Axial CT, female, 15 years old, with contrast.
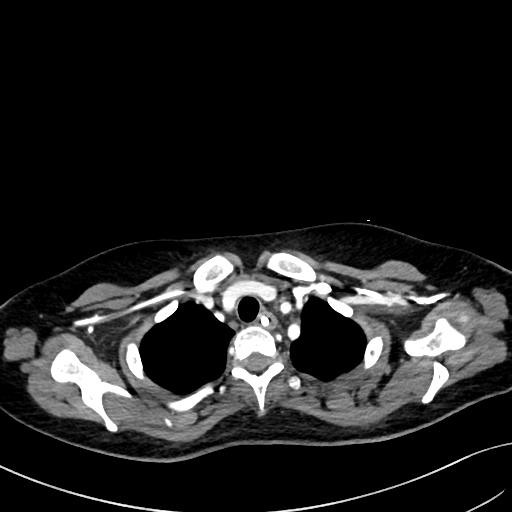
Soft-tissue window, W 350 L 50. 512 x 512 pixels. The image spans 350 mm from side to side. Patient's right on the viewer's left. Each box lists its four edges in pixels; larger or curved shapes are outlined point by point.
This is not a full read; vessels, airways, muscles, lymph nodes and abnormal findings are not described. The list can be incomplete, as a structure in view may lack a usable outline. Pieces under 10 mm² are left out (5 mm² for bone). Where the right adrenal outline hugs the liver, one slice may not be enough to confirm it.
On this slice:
[{"structure": "right lung", "location": ["outline (187, 301) (209, 310) (234, 333) (227, 347) (222, 373) (189, 393) (176, 394) (148, 377) (139, 349) (144, 335)"]},
{"structure": "vertebral canal", "location": ["left=245, top=353, right=269, bottom=370"]},
{"structure": "esophagus", "location": ["left=255, top=310, right=277, bottom=330"]},
{"structure": "left lung", "location": ["outline (312, 297) (322, 299) (336, 312) (353, 320) (366, 337) (361, 361) (347, 373) (329, 381) (298, 370) (290, 359) (290, 345) (300, 334) (302, 308)"]},
{"structure": "bone", "location": ["outline (65, 349) (73, 352) (79, 361) (92, 370) (101, 381) (119, 386) (129, 394) (128, 397) (112, 391) (105, 391) (101, 395) (103, 410) (117, 428) (114, 431) (108, 429) (104, 419) (95, 410) (84, 403) (81, 397) (81, 389) (75, 382) (60, 382) (52, 376) (52, 363) (56, 356)", "left=126, top=344, right=142, bottom=378", "outline (174, 300) (177, 301) (177, 307) (175, 310) (160, 321) (156, 321) (154, 319) (156, 314)", "outline (205, 388) (210, 388) (211, 392) (207, 393) (188, 409) (178, 410) (170, 405) (174, 402) (183, 400)", "left=194, top=256, right=232, bottom=287", "outline (277, 362) (280, 363) (283, 367) (269, 380) (264, 393) (263, 407) (260, 408) (257, 396) (252, 386) (245, 380) (234, 376) (232, 374) (232, 370) (235, 367) (240, 367) (251, 375) (255, 375) (258, 377) (262, 375) (272, 364)", "left=234, top=327, right=275, bottom=360", "left=268, top=253, right=315, bottom=281", "left=289, top=377, right=299, bottom=386", "outline (329, 297) (346, 304) (351, 308) (352, 314) (350, 316) (346, 316) (334, 309) (327, 300)", "left=365, top=337, right=382, bottom=367", "outline (440, 318) (445, 319) (453, 329) (464, 337) (465, 341) (463, 345) (457, 349) (447, 349) (433, 356) (425, 354) (420, 356) (410, 355) (406, 351) (405, 343) (409, 340) (415, 341) (429, 335) (434, 330) (435, 324)", "outline (435, 362) (442, 365) (447, 370) (448, 377) (435, 392) (432, 398) (429, 401) (424, 402) (422, 401) (422, 398) (427, 392) (433, 379) (433, 365)"]},
{"structure": "body surface (skin)", "location": ["outline (338, 222) (390, 228) (422, 240) (466, 250) (509, 268) (511, 390) (479, 401) (417, 431) (383, 441) (335, 446) (236, 445) (167, 463) (135, 461) (75, 447) (32, 429) (0, 410) (0, 305) (25, 288) (105, 250) (132, 242) (263, 234)"]}]